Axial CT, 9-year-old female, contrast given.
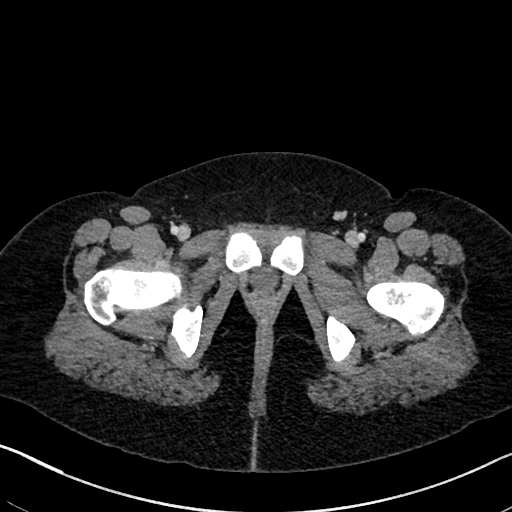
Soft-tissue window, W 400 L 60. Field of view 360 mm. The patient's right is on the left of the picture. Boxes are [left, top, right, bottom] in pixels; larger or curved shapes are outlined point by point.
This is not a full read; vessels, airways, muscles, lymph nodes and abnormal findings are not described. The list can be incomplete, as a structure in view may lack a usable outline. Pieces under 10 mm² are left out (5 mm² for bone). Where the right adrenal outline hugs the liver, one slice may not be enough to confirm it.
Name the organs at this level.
Right proximal femur, urinary bladder, rectum and left proximal femur.
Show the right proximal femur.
Outline 111,268 165,272 175,278 178,284 176,294 157,307 130,309 117,306 114,310 115,321 109,325 101,324 86,309 84,288 85,283 97,272.
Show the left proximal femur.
Outline 386,282 422,282 437,289 443,295 445,301 442,313 433,327 425,333 413,335 399,320 374,309 368,302 367,292 373,285.
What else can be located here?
- Urinary bladder: outline 264,265 270,265 277,270 279,274 279,281 273,290 261,293 256,291 252,287 250,282 250,272 253,268 261,267
- Rectum: outline 256,294 275,295 274,312 267,319 260,317 256,312 254,307 254,296
- Other bones: outline 197,306 199,306 202,310 200,335 195,350 188,357 180,349 178,343 171,334 174,319 173,317 176,312 183,307 192,312; outline 241,232 246,233 255,241 261,254 261,262 259,265 253,265 247,269 236,272 230,269 226,264 226,251 232,235; outline 287,236 296,236 301,240 303,265 301,269 294,275 287,273 277,266 272,265 270,260 275,248; outline 330,316 332,316 340,323 342,323 354,337 353,345 348,354 339,361 336,361 332,357 328,345 326,324
- Skin surface: outline 246,152 297,152 321,156 365,174 394,194 415,188 439,190 477,206 509,229 511,410 473,423 434,445 374,463 316,473 243,475 205,471 177,463 156,463 105,447 60,427 22,403 0,396 0,249 3,245 39,213 72,196 97,191 129,194 190,166